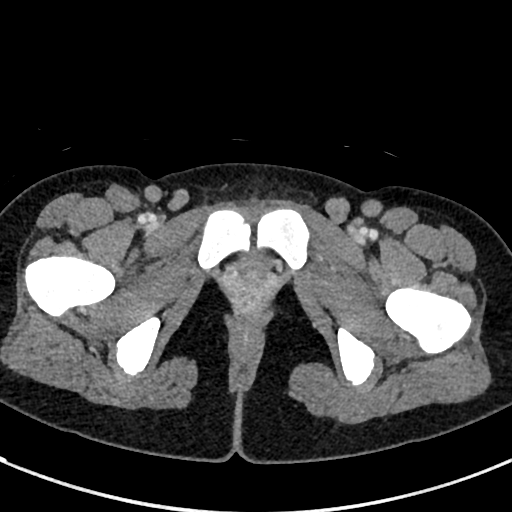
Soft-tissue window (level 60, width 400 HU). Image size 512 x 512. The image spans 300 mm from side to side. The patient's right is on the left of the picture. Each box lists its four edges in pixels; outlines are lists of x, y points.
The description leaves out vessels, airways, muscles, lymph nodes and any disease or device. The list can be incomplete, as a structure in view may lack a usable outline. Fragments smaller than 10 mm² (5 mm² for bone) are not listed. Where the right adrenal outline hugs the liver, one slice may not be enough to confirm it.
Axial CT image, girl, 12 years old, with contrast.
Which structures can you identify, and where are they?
Right proximal femur at outline (44, 257) (78, 258) (101, 266) (113, 276) (113, 289) (105, 298) (97, 302) (68, 307) (59, 315) (51, 315) (34, 301) (25, 282) (27, 266); about 13.5 cm² on this slice. Left proximal femur at outline (399, 288) (424, 290) (455, 300) (466, 309) (470, 316) (468, 328) (457, 342) (443, 351) (426, 352) (420, 347) (418, 339) (395, 323) (386, 311) (388, 296); about 13.0 cm² on this slice. Other bones at left=116, top=317, right=160, bottom=375; left=198, top=210, right=250, bottom=268; left=257, top=209, right=308, bottom=269; left=337, top=328, right=374, bottom=385. Outer skin contour at outline (228, 162) (302, 168) (364, 189) (403, 186) (425, 190) (460, 203) (484, 219) (511, 249) (510, 409) (424, 443) (348, 459) (261, 465) (240, 458) (203, 463) (125, 451) (55, 431) (1, 407) (1, 207) (39, 180) (81, 166) (120, 165) (150, 176) (162, 176) (196, 166).